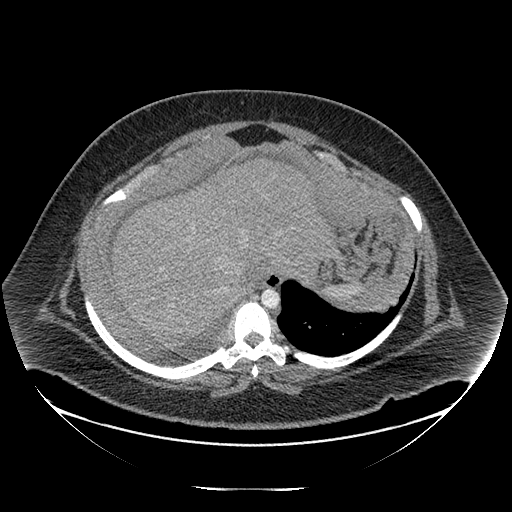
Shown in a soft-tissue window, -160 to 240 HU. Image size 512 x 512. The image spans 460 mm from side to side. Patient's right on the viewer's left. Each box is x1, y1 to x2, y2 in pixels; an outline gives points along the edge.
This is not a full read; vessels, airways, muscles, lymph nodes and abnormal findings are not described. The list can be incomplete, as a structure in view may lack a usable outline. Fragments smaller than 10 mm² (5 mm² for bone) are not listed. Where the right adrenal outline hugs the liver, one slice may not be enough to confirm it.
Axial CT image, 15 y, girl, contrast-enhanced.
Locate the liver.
Outline [253, 157, 285, 162, 308, 177, 322, 218, 336, 243, 342, 269, 333, 258, 325, 256, 320, 261, 315, 281, 309, 286, 287, 274, 270, 272, 260, 286, 243, 293, 189, 341, 173, 349, 163, 347, 138, 324, 117, 293, 112, 273, 116, 233, 137, 209, 189, 190, 222, 168].
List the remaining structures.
Spinal canal: outline [253, 332, 257, 333, 260, 336, 260, 340, 258, 344, 255, 346, 251, 346, 245, 340, 245, 336]
Left lung: outline [290, 280, 333, 308, 349, 314, 385, 314, 392, 308, 397, 310, 371, 339, 359, 347, 337, 355, 313, 353, 291, 343, 279, 327, 277, 319, 283, 310, 282, 287]
Spleen: outline [345, 283, 359, 285, 363, 284, 364, 287, 361, 292, 354, 295, 337, 295, 331, 293, 326, 289, 331, 285]
Skeleton: outline [87, 302, 117, 343, 141, 360, 161, 368, 185, 366, 213, 354, 220, 348, 225, 351, 231, 348, 235, 343, 236, 313, 243, 305, 250, 302, 256, 303, 268, 316, 271, 328, 270, 341, 283, 349, 287, 348, 284, 351, 284, 363, 280, 365, 265, 354, 255, 360, 241, 357, 229, 368, 217, 361, 204, 371, 185, 378, 167, 378, 156, 375, 132, 365, 113, 351, 93, 325, 87, 310] with a hole [253, 330, 264, 337, 264, 340, 253, 349, 243, 341, 243, 338]; outline [119, 190, 121, 190, 124, 193, 124, 199, 109, 201, 105, 203, 110, 196]; x1=252 y1=365 x2=258 y2=376; outline [399, 316, 395, 326, 377, 346, 345, 365, 340, 365, 333, 368, 317, 367, 301, 361, 295, 355, 297, 353, 301, 353, 321, 358, 337, 358, 345, 356, 362, 348, 371, 342]; outline [404, 197, 409, 199, 414, 204, 420, 214, 422, 226, 419, 230, 414, 224, 402, 203, 401, 199]
Outer skin contour: outline [229, 89, 300, 92, 346, 104, 388, 126, 418, 154, 451, 200, 506, 294, 506, 308, 495, 347, 475, 381, 469, 385, 448, 383, 408, 399, 389, 401, 372, 413, 335, 423, 247, 431, 205, 429, 138, 415, 25, 365, 9, 323, 2, 283, 48, 201, 73, 164, 105, 129, 142, 106, 188, 92]